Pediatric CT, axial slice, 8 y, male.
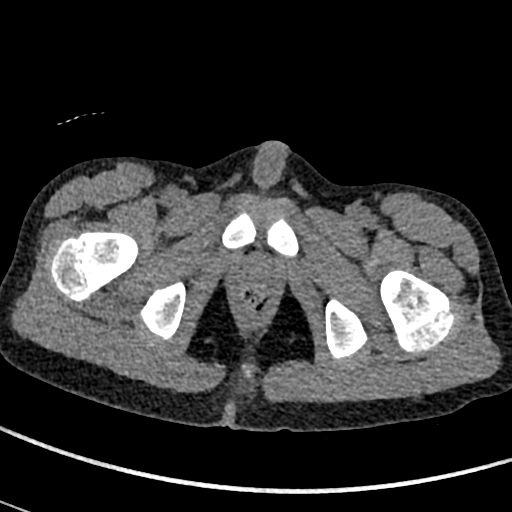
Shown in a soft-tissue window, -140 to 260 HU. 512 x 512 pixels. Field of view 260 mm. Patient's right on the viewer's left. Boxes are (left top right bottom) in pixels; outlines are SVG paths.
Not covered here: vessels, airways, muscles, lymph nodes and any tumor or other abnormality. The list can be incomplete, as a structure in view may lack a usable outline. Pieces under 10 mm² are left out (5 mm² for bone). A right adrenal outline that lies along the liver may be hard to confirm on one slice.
Structures:
[{"structure": "upper right femur", "location": ["outline M96 231L126 233L137 242L138 252L131 267L86 298L74 301L66 297L56 285L52 277V260L60 244L67 238L77 237L82 232Z"]},
{"structure": "rectum", "location": ["(233 283 279 331)"]},
{"structure": "prostate gland", "location": ["(236 250 277 282)"]},
{"structure": "upper left femur", "location": ["outline M394 269L408 272L440 290L448 298L453 311V323L447 335L421 353L407 354L401 350L380 296L382 279Z"]},
{"structure": "remaining bones", "location": ["(141 282 185 339)", "(222 213 255 247)", "(268 219 298 255)", "(325 299 366 358)"]},
{"structure": "body surface (skin)", "location": ["outline M262 142H279L288 146L326 177L339 183L418 186L446 194L469 209L483 228L510 290V392L476 401L448 415L421 421L350 431L254 432L194 427L121 411L58 389L1 359V274L12 258L30 204L55 176L80 162L119 156L202 165Z"]}]